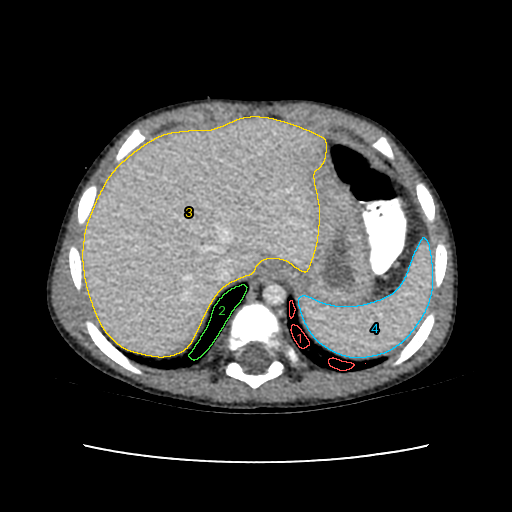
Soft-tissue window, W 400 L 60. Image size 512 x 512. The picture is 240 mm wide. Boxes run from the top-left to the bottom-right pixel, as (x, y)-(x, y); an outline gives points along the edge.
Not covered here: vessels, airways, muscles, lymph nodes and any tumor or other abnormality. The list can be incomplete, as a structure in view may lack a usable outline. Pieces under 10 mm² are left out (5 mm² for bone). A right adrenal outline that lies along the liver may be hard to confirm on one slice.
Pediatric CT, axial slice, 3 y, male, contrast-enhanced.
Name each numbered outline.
1: left lung
2: right lung
3: liver
4: spleen
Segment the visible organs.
Liver at outline (250, 116) (284, 121) (325, 139) (325, 158) (313, 175) (319, 204) (319, 225) (309, 268) (304, 272) (282, 259) (262, 260) (251, 274) (230, 282) (217, 293) (191, 343) (179, 353) (158, 357) (121, 347) (105, 332) (96, 316) (86, 287) (82, 261) (86, 225) (106, 180) (129, 155) (158, 136) (179, 131) (210, 130). Right lung at outline (241, 284) (244, 284) (247, 287) (242, 299) (231, 312) (209, 348) (197, 359) (191, 359) (188, 354) (206, 328) (214, 305) (224, 293) (231, 288). The spinal canal is at outline (250, 343) (260, 343) (269, 349) (271, 353) (271, 361) (269, 366) (265, 370) (260, 372) (251, 372) (244, 369) (240, 365) (240, 350) (245, 345). The esophagus is at outline (270, 260) (279, 261) (284, 264) (286, 268) (286, 276) (279, 283) (263, 283) (257, 277) (256, 274) (259, 266) (264, 262). The left lung is at (289, 300)-(295, 318); (290, 324)-(309, 348); (328, 357)-(354, 370). Spleen at outline (422, 237) (429, 244) (432, 290) (421, 319) (401, 343) (377, 355) (349, 357) (328, 349) (313, 337) (300, 312) (300, 296) (335, 306) (356, 306) (379, 300) (400, 285). Stomach at outline (322, 169) (330, 173) (343, 188) (357, 213) (372, 277) (371, 294) (361, 301) (333, 303) (317, 299) (310, 292) (312, 265) (321, 229) (321, 203) (316, 173). The large intestine is at outline (330, 141) (343, 142) (370, 156) (393, 177) (399, 189) (406, 219) (405, 243) (397, 259) (379, 276) (372, 272) (358, 207) (330, 167). Bones: (69, 247)-(81, 289); (78, 186)-(96, 223); outline (87, 322) (92, 323) (101, 334) (127, 359) (129, 363) (140, 372) (133, 372) (107, 356) (94, 343) (88, 332); (116, 129)-(144, 160); outline (275, 361) (279, 362) (283, 366) (281, 373) (274, 378) (265, 381) (256, 388) (253, 388) (246, 382) (234, 378) (226, 373) (227, 367) (231, 363) (236, 363) (247, 375) (263, 375) (267, 372) (268, 368); outline (251, 304) (260, 304) (264, 306) (275, 317) (278, 329) (272, 333) (269, 340) (277, 343) (274, 345) (268, 345) (263, 341) (250, 340) (235, 349) (231, 349) (230, 339) (232, 336) (232, 323) (238, 312) (243, 307); (288, 350)-(296, 360); (373, 137)-(392, 157); outline (429, 315) (433, 316) (433, 325) (427, 338) (419, 348) (409, 357) (397, 364) (396, 361) (399, 358) (402, 351) (415, 335) (424, 320); (416, 184)-(435, 220); (435, 244)-(447, 285). The skin surface is at outline (210, 98) (308, 100) (339, 106) (384, 127) (415, 159) (443, 204) (453, 234) (457, 263) (453, 326) (440, 353) (423, 370) (388, 389) (336, 403) (296, 408) (227, 409) (161, 397) (132, 387) (94, 367) (63, 338) (48, 307) (48, 273) (62, 221) (84, 174) (112, 138) (137, 118) (172, 104).